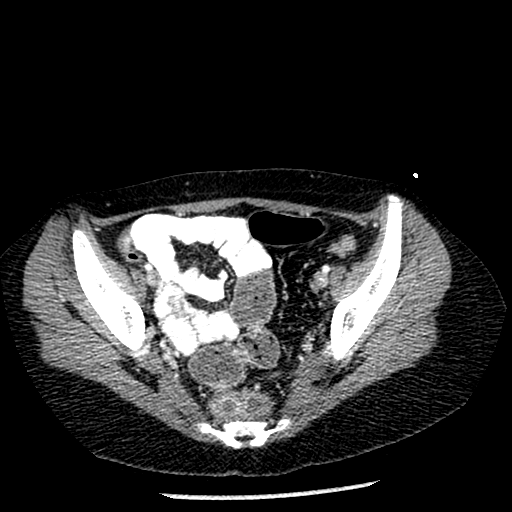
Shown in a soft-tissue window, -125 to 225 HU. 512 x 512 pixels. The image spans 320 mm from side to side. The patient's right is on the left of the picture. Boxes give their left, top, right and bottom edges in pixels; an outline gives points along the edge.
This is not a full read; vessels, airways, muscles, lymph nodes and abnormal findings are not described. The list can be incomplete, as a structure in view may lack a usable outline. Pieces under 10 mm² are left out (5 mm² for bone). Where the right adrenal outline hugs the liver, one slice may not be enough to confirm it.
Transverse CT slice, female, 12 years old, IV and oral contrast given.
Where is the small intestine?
Outline (145, 214) (179, 217) (216, 215) (245, 219) (250, 236) (271, 258) (270, 266) (250, 273) (237, 275) (209, 243) (185, 243) (173, 236) (170, 239) (182, 269) (197, 262) (199, 270) (211, 279) (221, 269) (227, 272) (224, 296) (220, 301) (213, 302) (191, 293) (186, 298) (206, 312) (225, 308) (239, 328) (235, 339) (200, 345) (188, 356) (166, 339) (153, 308) (161, 278) (146, 255) (137, 248) (131, 233) (134, 221); about 40.6 cm² on this slice.
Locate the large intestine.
Outline (130, 223) (131, 227) (129, 234) (134, 243) (135, 248) (145, 256) (144, 260) (141, 262) (127, 261) (123, 258) (117, 246) (117, 236); outline (266, 267) (273, 270) (277, 297) (272, 315) (265, 324) (265, 328) (277, 337) (279, 343) (279, 355) (274, 367) (262, 369) (246, 364) (241, 379) (233, 387) (217, 387) (194, 380) (187, 365) (200, 347) (222, 342) (233, 343) (245, 331) (236, 324) (228, 308) (236, 278); left=247, top=209, right=327, bottom=248; left=327, top=232, right=357, bottom=259; about 36.6 cm² on this slice.
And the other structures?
- Rectum: left=208, top=390, right=272, bottom=419; about 6.1 cm² on this slice
- Skeleton: outline (76, 230) (85, 235) (99, 262) (103, 264) (102, 267) (110, 275) (109, 277) (115, 278) (113, 280) (116, 283) (121, 283) (119, 287) (133, 296) (140, 307) (144, 318) (145, 337) (136, 350) (123, 344) (110, 331) (87, 300) (75, 268) (73, 235); outline (283, 419) (289, 421) (287, 425) (284, 428) (271, 433) (260, 445) (250, 444) (250, 442) (255, 437) (252, 432) (240, 435) (239, 434) (241, 432) (238, 430) (233, 437) (236, 441) (241, 444) (238, 447) (227, 445) (217, 436) (209, 432) (204, 433) (200, 429) (201, 426) (199, 425) (207, 424) (215, 430) (224, 432) (226, 430) (224, 425) (230, 422) (264, 422) (266, 424) (263, 430) (266, 431) (276, 428) (279, 422); outline (390, 196) (396, 197) (401, 204) (401, 251) (396, 279) (364, 330) (367, 332) (364, 332) (349, 349) (350, 354) (337, 359) (328, 348) (331, 344) (333, 312) (339, 301) (347, 296) (346, 294) (353, 293) (363, 283) (375, 265) (385, 235)
- Outer skin contour: outline (258, 168) (302, 168) (384, 180) (407, 188) (419, 198) (483, 263) (503, 298) (501, 326) (479, 379) (454, 412) (416, 435) (345, 461) (310, 467) (272, 479) (166, 475) (127, 467) (100, 457) (58, 417) (24, 363) (1, 297) (1, 252) (55, 204) (75, 194) (120, 188) (188, 172)